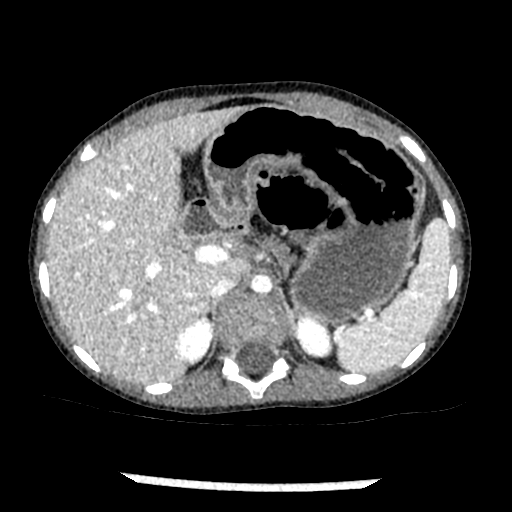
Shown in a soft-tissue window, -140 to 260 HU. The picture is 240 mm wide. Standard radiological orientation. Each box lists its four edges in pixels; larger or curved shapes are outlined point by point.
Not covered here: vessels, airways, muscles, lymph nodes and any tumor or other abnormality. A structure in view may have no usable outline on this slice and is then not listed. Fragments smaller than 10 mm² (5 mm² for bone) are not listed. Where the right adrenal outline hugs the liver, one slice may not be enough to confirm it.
Pediatric CT, axial slice, 5 y, girl, IV contrast given.
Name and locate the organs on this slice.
Spinal canal at left=237, top=343, right=274, bottom=372. Liver at outline (239, 106) (244, 107) (193, 150) (181, 154) (178, 232) (183, 243) (194, 246) (193, 259) (201, 264) (228, 260) (237, 244) (248, 244) (255, 250) (240, 279) (220, 279) (210, 290) (209, 299) (198, 317) (186, 324) (175, 338) (173, 354) (186, 367) (182, 375) (149, 383) (118, 376) (98, 363) (76, 341) (66, 327) (52, 293) (47, 248) (60, 196) (90, 162) (136, 132) (177, 116). The spleen is at outline (434, 218) (442, 219) (447, 225) (449, 263) (443, 298) (431, 326) (413, 348) (392, 365) (372, 372) (345, 369) (337, 355) (340, 336) (356, 324) (377, 318) (406, 289) (410, 273) (418, 261) (424, 232). Stomach: outline (257, 104) (323, 116) (365, 132) (395, 149) (414, 171) (418, 182) (418, 208) (411, 256) (398, 288) (384, 302) (336, 323) (297, 311) (290, 295) (290, 284) (306, 256) (308, 244) (318, 236) (343, 230) (350, 220) (349, 213) (336, 198) (297, 166) (285, 162) (270, 163) (254, 171) (254, 209) (249, 216) (232, 219) (216, 212) (204, 171) (206, 144) (225, 123). Pancreas at outline (262, 234) (271, 234) (277, 237) (297, 254) (298, 258) (290, 267) (287, 277) (285, 279) (283, 277) (282, 269) (275, 257) (269, 251) (261, 248) (258, 245) (258, 238). Duodenum at outline (195, 198) (203, 198) (207, 200) (214, 213) (220, 218) (229, 221) (246, 222) (246, 228) (241, 233) (233, 236) (213, 235) (203, 239) (185, 241) (181, 234) (180, 219) (186, 205). Small intestine: outline (278, 164) (293, 166) (328, 193) (346, 212) (348, 219) (345, 226) (316, 235) (304, 243) (296, 243) (287, 232) (264, 220) (256, 207) (254, 176) (259, 168). The right adrenal gland is at left=202, top=300, right=216, bottom=326. Left adrenal gland at outline (278, 288) (281, 289) (292, 311) (295, 324) (294, 329) (290, 323) (286, 310) (279, 295). The right kidney is at left=175, top=317, right=211, bottom=364. Left kidney: left=296, top=317, right=331, bottom=357. Skeleton at left=39, top=262, right=49, bottom=296; left=43, top=198, right=56, bottom=223; left=74, top=345, right=99, bottom=371; left=80, top=144, right=96, bottom=161; left=146, top=382, right=171, bottom=394; outline (226, 357) (230, 358) (237, 365) (238, 374) (240, 376) (254, 383) (260, 381) (267, 376) (272, 371) (274, 363) (280, 358) (284, 360) (288, 368) (285, 371) (285, 375) (283, 377) (274, 380) (269, 384) (263, 391) (261, 397) (254, 398) (252, 397) (249, 390) (246, 387) (239, 382) (228, 379) (222, 372) (222, 368) (224, 366) (224, 359); left=340, top=373, right=365, bottom=384; left=400, top=136, right=425, bottom=161; left=401, top=342, right=425, bottom=367; left=443, top=199, right=455, bottom=228; left=447, top=265, right=457, bottom=298. Outer skin contour: outline (278, 81) (320, 83) (360, 96) (409, 127) (437, 158) (463, 204) (471, 244) (467, 290) (453, 328) (438, 350) (408, 377) (379, 393) (344, 405) (190, 415) (151, 409) (119, 397) (89, 379) (64, 356) (50, 336) (36, 305) (28, 267) (28, 248) (34, 212) (44, 188) (60, 164) (85, 137) (146, 96) (183, 86).